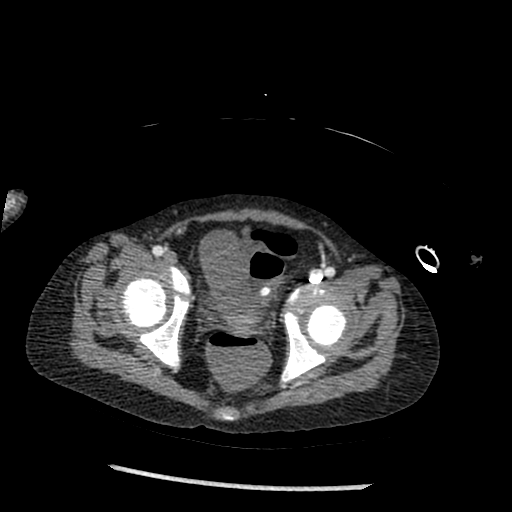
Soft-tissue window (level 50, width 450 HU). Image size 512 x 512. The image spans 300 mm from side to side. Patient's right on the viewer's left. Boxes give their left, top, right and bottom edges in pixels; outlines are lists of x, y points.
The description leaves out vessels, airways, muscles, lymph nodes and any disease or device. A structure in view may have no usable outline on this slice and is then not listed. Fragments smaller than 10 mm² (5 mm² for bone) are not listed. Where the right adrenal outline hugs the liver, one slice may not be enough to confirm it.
Transverse CT slice, female aged 6, IV and oral contrast given.
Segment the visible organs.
[{"structure": "head of the right femur", "location": ["outline (139, 279) (154, 281) (159, 285) (164, 294) (166, 304) (165, 311) (162, 317) (151, 325) (141, 326) (131, 323) (126, 316) (122, 302) (122, 292) (124, 288)"], "area": "area 5.8 cm²"},
{"structure": "large bowel", "location": ["outline (255, 227) (294, 235) (299, 241) (299, 251) (285, 263) (285, 272) (279, 280) (262, 281) (248, 274) (250, 251) (246, 247) (245, 275) (254, 290) (240, 311) (224, 314) (206, 280) (198, 252) (200, 240) (207, 232) (226, 229) (243, 243) (243, 234)"], "area": "area 19.3 cm²"},
{"structure": "rectum", "location": ["outline (216, 330) (224, 330) (241, 336) (257, 335) (268, 346) (272, 355) (272, 363) (251, 386) (229, 392) (213, 376) (206, 360) (205, 343) (208, 336)"], "area": "area 10.9 cm²"},
{"structure": "bladder", "location": ["outline (265, 284) (270, 284) (273, 287) (274, 294) (272, 299) (263, 305) (249, 306) (249, 302) (258, 290)"], "area": "area 1.3 cm²"},
{"structure": "head of the left femur", "location": ["outline (320, 305) (328, 305) (336, 308) (341, 312) (344, 318) (343, 329) (339, 337) (333, 343) (328, 345) (323, 345) (317, 342) (310, 335) (307, 328) (310, 316) (315, 308)"], "area": "area 4.0 cm²"},
{"structure": "remaining bones", "location": ["outline (176, 295) (183, 301) (186, 301) (188, 305) (178, 330) (178, 361) (177, 365) (173, 366) (163, 362) (140, 340) (140, 337) (142, 334) (149, 333) (162, 326) (170, 318) (174, 306) (174, 297)", "outline (172, 267) (176, 268) (184, 276) (189, 289) (188, 293) (178, 291) (173, 287) (174, 285) (172, 283) (171, 276) (172, 272) (170, 269)", "outline (288, 312) (296, 317) (301, 334) (304, 336) (308, 344) (318, 354) (324, 357) (324, 361) (298, 376) (284, 381) (282, 379) (282, 376) (287, 365) (290, 351) (289, 336) (284, 316)", "left=289, top=289, right=299, bottom=301"]},
{"structure": "body surface (skin)", "location": ["outline (222, 194) (276, 196) (312, 208) (338, 224) (417, 289) (435, 324) (439, 359) (427, 388) (410, 405) (378, 419) (308, 431) (224, 433) (200, 426) (181, 429) (145, 421) (71, 391) (53, 383) (32, 366) (26, 351) (32, 310) (56, 269) (75, 248) (94, 236) (178, 202)"]}]